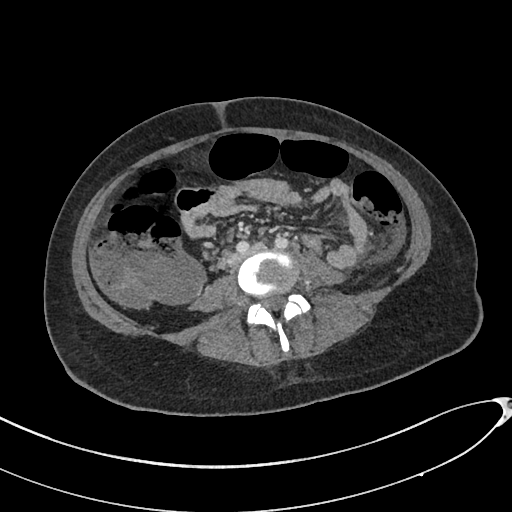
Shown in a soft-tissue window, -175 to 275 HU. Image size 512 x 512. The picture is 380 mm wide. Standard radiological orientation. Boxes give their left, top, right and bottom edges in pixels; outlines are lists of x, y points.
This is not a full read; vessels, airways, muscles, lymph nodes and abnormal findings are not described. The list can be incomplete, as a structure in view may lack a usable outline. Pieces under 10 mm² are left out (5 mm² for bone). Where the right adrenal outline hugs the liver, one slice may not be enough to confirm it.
Pediatric CT, axial slice, 15-year-old girl, with contrast.
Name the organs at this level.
Large bowel and small bowel.
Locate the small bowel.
Outline (262, 177) (285, 180) (304, 197) (305, 203) (298, 207) (279, 207) (238, 194) (234, 198) (237, 204) (258, 204) (259, 211) (256, 213) (242, 211) (222, 217) (213, 216) (208, 212) (195, 223) (214, 225) (216, 233) (202, 239) (187, 238) (174, 204) (174, 194) (178, 188) (184, 185) (226, 184); outline (302, 233) (311, 233) (319, 237) (323, 253) (321, 257) (300, 241) (299, 235); outline (337, 178) (340, 178) (347, 184) (348, 201) (365, 220) (368, 226) (368, 238) (363, 251) (357, 260) (345, 269) (337, 269) (330, 265) (326, 260) (326, 254) (329, 250) (346, 243) (354, 243) (354, 238) (350, 231) (346, 213) (340, 198) (331, 193) (325, 199) (316, 203) (310, 201) (310, 196) (313, 192) (327, 186) (332, 180).
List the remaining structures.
- Large bowel: outline (177, 161) (185, 162) (187, 169) (179, 176) (176, 186) (160, 195) (155, 204) (179, 222) (182, 246) (202, 263) (205, 282) (191, 302) (179, 307) (156, 300) (142, 310) (123, 307) (109, 299) (97, 286) (89, 265) (88, 246) (104, 232) (109, 204) (132, 179) (144, 171); outline (234, 131) (255, 131) (286, 138) (311, 138) (330, 142) (341, 146) (350, 154) (349, 164) (337, 177) (320, 178) (294, 172) (278, 158) (263, 172) (235, 181) (223, 180) (211, 172) (206, 155) (210, 144) (218, 135); left=350, top=168, right=404, bottom=233
- Bone: outline (263, 252) (282, 254) (287, 256) (290, 262) (288, 265) (282, 265) (274, 258) (266, 258) (262, 260) (259, 264) (258, 270) (255, 273) (256, 280) (259, 283) (268, 284) (274, 287) (264, 294) (249, 293) (245, 291) (238, 283) (239, 269) (244, 261) (249, 257); left=248, top=304, right=275, bottom=328; left=277, top=323, right=288, bottom=351; left=284, top=294, right=309, bottom=319
- Body surface (skin): outline (254, 96) (302, 100) (345, 114) (399, 145) (441, 183) (465, 218) (475, 243) (476, 285) (482, 308) (479, 329) (464, 348) (404, 377) (372, 389) (293, 409) (254, 415) (170, 415) (131, 409) (105, 399) (68, 374) (46, 326) (46, 257) (62, 206) (89, 164) (113, 141) (141, 122) (189, 104)